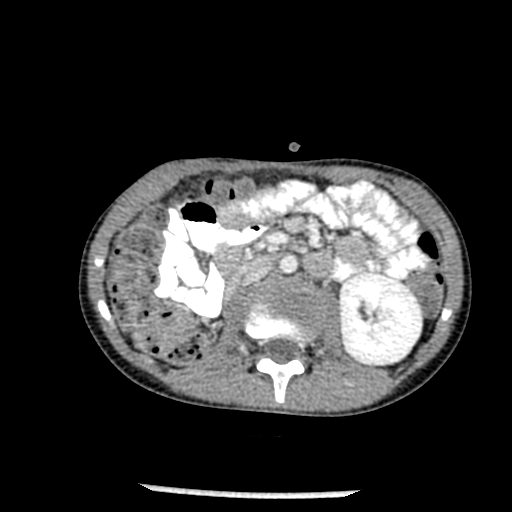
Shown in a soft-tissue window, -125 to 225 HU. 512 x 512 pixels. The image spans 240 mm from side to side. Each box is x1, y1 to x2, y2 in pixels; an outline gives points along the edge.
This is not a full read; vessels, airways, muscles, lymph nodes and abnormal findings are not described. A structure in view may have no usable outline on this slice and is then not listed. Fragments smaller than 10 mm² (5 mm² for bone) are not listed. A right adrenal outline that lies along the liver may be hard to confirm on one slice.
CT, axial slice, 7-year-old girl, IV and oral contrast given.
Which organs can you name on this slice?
Spinal canal, duodenum, small intestine, large intestine and left kidney.
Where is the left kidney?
Outline [363, 271, 399, 282, 413, 293, 421, 307, 419, 335, 396, 363, 360, 363, 345, 349, 340, 323, 340, 290, 352, 277].
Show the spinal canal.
Outline [274, 337, 283, 337, 293, 340, 299, 348, 298, 354, 294, 358, 282, 363, 276, 362, 263, 355, 259, 351, 260, 344, 264, 340].
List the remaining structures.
- Duodenum: outline [271, 254, 279, 254, 282, 257, 262, 263, 244, 273, 240, 277, 235, 289, 227, 302, 224, 304, 225, 283, 232, 273, 241, 264, 248, 260, 252, 260]
- Small intestine: outline [282, 177, 310, 180, 322, 189, 329, 183, 344, 184, 351, 178, 374, 182, 421, 222, 415, 245, 424, 259, 439, 263, 410, 269, 402, 278, 370, 268, 357, 269, 340, 282, 312, 277, 301, 268, 303, 255, 329, 248, 336, 236, 352, 230, 332, 229, 308, 217, 304, 232, 275, 227, 248, 244, 243, 257, 222, 283, 219, 314, 215, 318, 162, 299, 155, 293, 162, 278, 159, 265, 165, 250, 165, 231, 170, 222, 168, 204, 173, 198, 193, 192, 206, 203, 222, 208, 273, 192]
- Large intestine: outline [157, 203, 165, 205, 167, 223, 161, 232, 163, 247, 153, 295, 166, 304, 184, 307, 203, 317, 214, 331, 209, 350, 184, 366, 138, 350, 117, 323, 108, 295, 106, 272, 115, 238, 147, 208]; outline [268, 175, 276, 178, 273, 187, 270, 190, 242, 197, 230, 203, 219, 205, 212, 203, 196, 187, 197, 185, 213, 178, 233, 180, 239, 176, 249, 176, 258, 179]; outline [433, 267, 439, 268, 443, 273, 444, 296, 439, 314, 432, 319, 427, 315, 417, 294, 405, 283, 404, 280, 413, 271, 423, 271]; outline [427, 229, 429, 229, 433, 233, 439, 245, 439, 253, 433, 257, 427, 257, 419, 248, 417, 242, 420, 234]
- Bones: x1=98 y1=300 x2=110 y2=320; outline [252, 313, 254, 313, 257, 316, 261, 314, 264, 316, 267, 315, 272, 320, 280, 319, 287, 321, 294, 326, 296, 331, 293, 334, 279, 333, 267, 338, 252, 337, 246, 331, 246, 323, 253, 317]; outline [263, 358, 269, 358, 277, 364, 286, 364, 296, 359, 301, 363, 304, 368, 304, 370, 301, 373, 292, 374, 288, 379, 282, 402, 277, 401, 275, 398, 274, 381, 271, 375, 266, 372, 261, 372, 257, 368, 258, 363]
- Skin surface: outline [194, 157, 361, 159, 399, 168, 428, 185, 446, 205, 459, 227, 471, 273, 467, 321, 458, 343, 443, 365, 405, 397, 366, 413, 343, 417, 297, 416, 193, 405, 154, 393, 124, 375, 101, 350, 82, 313, 78, 280, 84, 245, 100, 215, 134, 181, 160, 164]